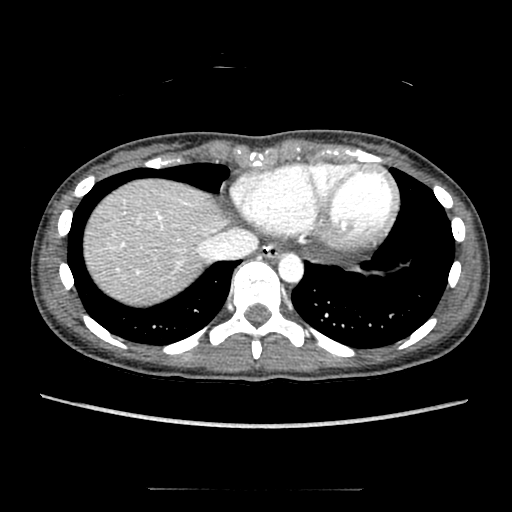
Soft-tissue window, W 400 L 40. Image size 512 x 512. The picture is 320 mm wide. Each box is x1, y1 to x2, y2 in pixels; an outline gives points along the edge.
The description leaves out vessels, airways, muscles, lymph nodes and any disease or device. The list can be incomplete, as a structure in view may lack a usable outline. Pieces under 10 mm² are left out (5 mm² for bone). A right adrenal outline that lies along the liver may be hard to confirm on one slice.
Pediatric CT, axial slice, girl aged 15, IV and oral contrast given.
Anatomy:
| Label | Position |
|---|---|
| Right lung | outline [195, 159, 228, 166, 230, 177, 217, 194, 163, 179, 136, 180, 108, 195, 88, 222, 84, 237, 87, 266, 103, 290, 129, 304, 146, 305, 163, 300, 186, 286, 213, 262, 238, 262, 227, 300, 209, 324, 163, 346, 130, 343, 89, 316, 76, 297, 74, 278, 64, 256, 64, 241, 70, 230, 74, 208, 97, 181, 110, 174, 134, 167, 160, 168] |
| Liver | outline [140, 178, 167, 179, 203, 190, 214, 198, 230, 220, 195, 246, 197, 255, 207, 260, 195, 278, 173, 295, 146, 306, 120, 301, 103, 291, 90, 276, 83, 252, 84, 231, 99, 202, 120, 186] |
| Right breast | outline [157, 136, 179, 136, 197, 140, 198, 142, 184, 149, 130, 159, 93, 171, 90, 170, 90, 167, 102, 154, 129, 142] |
| Heart | outline [296, 162, 377, 163, 385, 168, 399, 197, 397, 212, 387, 233, 369, 247, 341, 252, 308, 237, 271, 235, 245, 223, 230, 206, 229, 188, 234, 181, 247, 170, 267, 170] |
| Spinal canal | outline [256, 303, 268, 307, 271, 311, 270, 317, 261, 325, 253, 325, 245, 317, 245, 310, 249, 306] |
| Esophagus | outline [266, 241, 277, 241, 282, 245, 282, 252, 278, 257, 267, 257, 261, 253, 260, 247] |
| Left lung | outline [392, 169, 410, 176, 433, 193, 449, 222, 453, 260, 435, 307, 418, 327, 389, 343, 356, 346, 309, 323, 294, 306, 292, 292, 304, 277, 307, 264, 338, 268, 366, 279, 384, 279, 410, 266, 413, 255, 395, 256, 378, 267, 371, 264, 387, 240, 402, 205, 400, 188] with a hole [325, 311, 330, 315, 321, 322, 319, 319] |
| Left breast | outline [364, 135, 385, 138, 412, 150, 423, 158, 429, 167, 429, 171, 423, 170, 403, 159, 383, 151, 344, 142, 344, 140, 347, 138] |
| Skeleton | outline [65, 210, 69, 210, 71, 212, 71, 222, 68, 231, 62, 235, 58, 231, 58, 220, 60, 215]; x1=60 y1=264 x2=73 y2=288; x1=75 y1=177 x2=93 y2=195; outline [86, 316, 104, 328, 114, 339, 120, 342, 123, 346, 121, 347, 114, 345, 97, 336, 86, 325, 84, 321, 84, 318]; x1=147 y1=158 x2=165 y2=167; outline [200, 331, 202, 331, 202, 333, 198, 338, 197, 343, 190, 349, 181, 353, 173, 354, 167, 353, 165, 351, 165, 348, 167, 346, 188, 338]; outline [249, 262, 261, 262, 277, 278, 279, 312, 283, 318, 302, 329, 304, 334, 303, 342, 300, 345, 295, 345, 286, 336, 274, 331, 263, 335, 239, 331, 217, 344, 211, 342, 211, 331, 229, 320, 236, 311, 233, 291, 234, 277, 238, 270] with a hole [256, 302, 262, 303, 271, 312, 270, 318, 258, 328, 255, 328, 244, 317, 245, 310]; x1=252 y1=341 x2=261 y2=358; x1=254 y1=156 x2=262 y2=165; outline [313, 330, 349, 348, 352, 351, 352, 354, 348, 356, 340, 356, 331, 353, 321, 347, 318, 343, 317, 338, 312, 332]; x1=347 y1=150 x2=378 y2=161; outline [431, 319, 435, 321, 435, 324, 423, 337, 406, 347, 402, 347, 402, 345, 410, 338, 417, 329]; x1=434 y1=186 x2=451 y2=207; x1=448 y1=262 x2=460 y2=285; x1=452 y1=218 x2=465 y2=240 |
| Outer skin contour | outline [313, 129, 363, 132, 398, 142, 443, 171, 472, 203, 487, 241, 489, 285, 485, 304, 475, 325, 451, 351, 408, 371, 371, 379, 294, 383, 150, 377, 121, 371, 79, 353, 46, 323, 32, 291, 32, 247, 52, 196, 82, 165, 116, 146, 162, 134, 226, 132, 261, 136] |